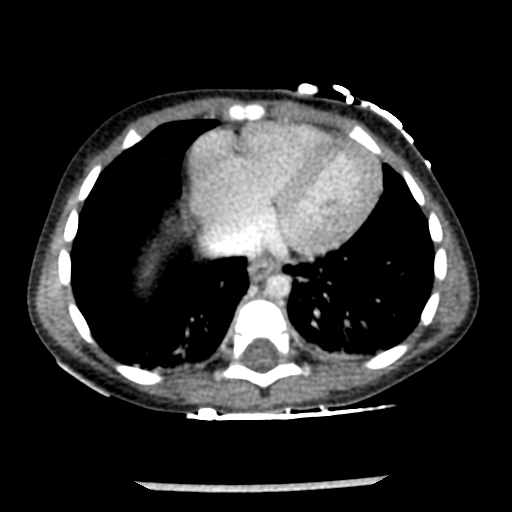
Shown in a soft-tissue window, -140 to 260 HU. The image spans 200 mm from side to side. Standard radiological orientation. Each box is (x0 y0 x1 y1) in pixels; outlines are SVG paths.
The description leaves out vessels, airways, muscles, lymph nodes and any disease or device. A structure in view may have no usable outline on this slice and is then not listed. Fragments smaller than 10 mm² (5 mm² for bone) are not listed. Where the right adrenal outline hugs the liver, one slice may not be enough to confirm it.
CT, axial slice, male under 2 years old, with intravenous and oral contrast.
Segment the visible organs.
Spinal canal: (243 338 278 372)
Right lung: outline M185 120H212L215 124L186 148L179 167L178 192L159 204L153 222L133 244L123 288L128 303L136 313L149 314L169 296L174 284L189 272L228 258L243 260L247 285L225 332L210 351H192L186 330L184 338L162 359L155 360L147 354L141 359L131 360L116 354L99 340L78 305L72 283L74 240L84 204L102 172L158 127Z
Left lung: outline M386 165L403 180L427 223L433 249V278L429 295L417 322L396 342L369 349L345 345L330 347L316 338L306 337L293 324L288 313L290 294L299 284L325 282L321 263L358 231L375 208L384 191Z with a hole M316 306L322 313L319 331L309 324Z
Heart: outline M260 120L300 122L325 128L349 138L379 160L381 186L372 208L359 226L331 249L303 258L209 257L198 244L186 191V165L190 150L194 142L209 130Z
Esophagus: (249 260 274 282)
Liver: outline M182 192L185 197L187 214L191 223L192 231L175 239L163 250L146 278L140 284L138 282V268L142 258L153 237L171 213Z
Bones: (58 249 70 284); (63 210 77 241); (69 304 91 341); (78 166 100 200); (117 366 160 384); (123 130 140 147); outline M289 363L294 364L303 372L307 373L302 372L294 375L280 377L265 386H261L248 379L232 378L223 375V373L233 364H239L254 372L266 373L280 364Z; (230 105 263 119); (233 299 288 357); (350 126 380 153); (366 346 406 368); (403 171 424 204); (422 293 438 324); (429 213 442 241); (434 249 446 279)
Skin surface: outline M196 89L294 90L365 106L390 122L417 149L433 173L469 244L479 282V301L465 334L432 363L370 397L343 407L306 411L219 413L210 407H202L192 413L157 411L105 395L62 367L37 335L26 299L36 245L58 184L79 148L111 116L153 96Z